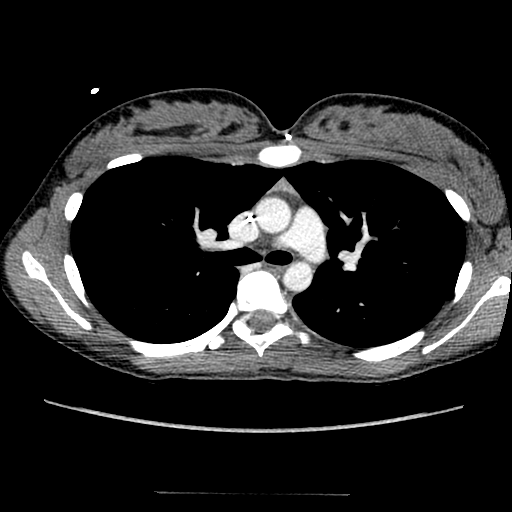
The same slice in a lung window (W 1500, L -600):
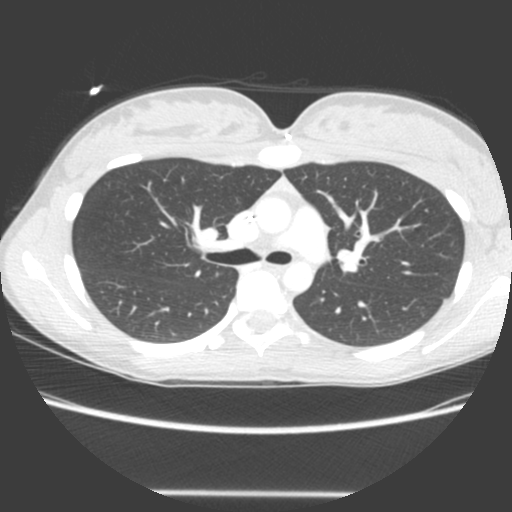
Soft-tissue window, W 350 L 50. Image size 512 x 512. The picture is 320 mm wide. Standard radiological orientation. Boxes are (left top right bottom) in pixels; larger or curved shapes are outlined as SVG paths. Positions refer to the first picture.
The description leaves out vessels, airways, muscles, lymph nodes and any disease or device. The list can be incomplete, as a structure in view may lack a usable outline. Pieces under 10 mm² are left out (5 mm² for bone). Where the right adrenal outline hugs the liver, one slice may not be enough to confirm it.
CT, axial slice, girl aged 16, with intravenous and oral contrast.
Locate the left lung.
Outline M353 161L389 164L436 188L459 217L465 236L463 258L451 294L420 327L378 345H347L330 339L313 329L298 314L293 303L311 286L316 271L332 259L328 248L330 227L282 171L309 162L337 164Z with a hole M325 193L346 215L354 216L348 228Z with a hole M361 209L368 211L366 217L370 233H381L382 236L378 242L367 244L362 253L365 259L360 261L355 272H343L335 256L340 249L351 250L359 238Z with a hole M398 219L401 229L389 232L388 230Z.
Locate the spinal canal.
At (248 309 273 331).
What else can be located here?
Right lung: outline M158 158H190L226 166H259L271 171V186L250 207L229 220L225 225L227 236L224 239L218 237L214 227H200L201 208L199 205L193 207V220L189 225L193 232V246L201 252L203 260L209 252H225L238 264L231 266L237 271L235 294L225 314L214 325L194 337L166 343L137 339L108 320L90 298L72 250V225L88 189L110 170Z
Esophagus: (264 263 284 272)
Right breast: outline M198 88L225 90L249 100L266 118L267 134L252 142L124 143L98 153L74 177L67 178L60 173L59 161L67 145L110 110L144 96Z
Left breast: outline M346 93L402 98L436 109L464 125L487 148L499 170L507 200L503 220L491 226L482 224L465 184L438 161L412 153L310 139L297 132L298 121L309 107L329 96Z
Bones: outline M24 252H28L41 265L51 286L59 293L67 305L75 313L88 322L90 326L88 329L81 326L65 311L55 294L46 283L40 279L30 277L26 271L22 259Z; outline M66 255L70 256L75 263L83 287V296L87 304H85L78 297L67 278L64 268V258Z; (65 193 81 219); outline M129 154H138L141 157L137 161L125 163L114 167H108V164L113 159Z; outline M256 271H264L275 279L286 304L284 312L276 314L263 308L251 311L238 309L218 333L223 341L213 349L206 344L202 350L196 352L151 357L134 348L131 343L133 341L148 344H176L196 338L210 330L226 316L231 304L238 306L239 282L248 273Z; outline M237 320H241L244 323L250 330L251 335L264 334L271 330L277 324L286 325L291 330V333L284 335L269 344L263 350L260 356L253 346L239 337L234 332L233 324Z; (259 145 300 166); (300 333 307 343); outline M417 332L423 333L420 340L416 344L396 356L379 361H368L355 355L366 350L397 342Z; outline M501 276H505L509 279V289L505 294L492 296L485 300L478 307L469 320L454 334L428 352H423V349L426 346L439 341L453 329L459 326L471 313L476 304L491 287L492 284Z; outline M447 190H451L456 193L464 201L469 211V218L467 220L464 219L451 204L446 195Z; outline M466 262H469L472 268L470 280L459 299L454 301L456 296L455 288L458 276L460 270Z
Skin surface: outline M181 88L229 90L248 99L279 127L292 124L312 105L328 96L366 92L426 104L471 130L496 161L506 187V205L510 213V299L490 349L467 361L383 385L213 379L145 381L101 367L33 325L1 291V235L20 214L66 145L87 124L128 100Z